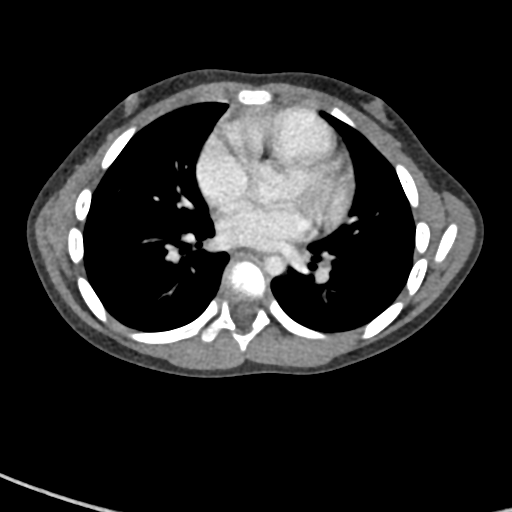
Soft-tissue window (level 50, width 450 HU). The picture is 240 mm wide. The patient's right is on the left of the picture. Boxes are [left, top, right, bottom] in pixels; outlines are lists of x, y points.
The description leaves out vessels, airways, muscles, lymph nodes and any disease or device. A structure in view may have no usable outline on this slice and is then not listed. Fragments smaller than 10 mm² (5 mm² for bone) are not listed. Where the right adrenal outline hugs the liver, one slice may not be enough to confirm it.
Pediatric CT, axial slice, female, 5 years old, with contrast.
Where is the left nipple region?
At [360, 98, 394, 126].
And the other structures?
Spinal canal: [230, 300, 256, 328]
Right lung: outline 207,102 226,106 199,146 193,167 195,185 207,207 213,234 198,239 194,232 183,231 178,239 152,236 145,237 140,243 162,242 163,260 174,266 189,253 197,252 207,255 222,252 227,255 227,261 221,270 215,294 194,319 160,331 131,327 106,308 86,270 84,230 92,197 108,169 141,130 175,110 with a hole 177,183 197,208 194,212 184,208 179,210 175,206 with a hole 178,279 180,284 169,299 164,296 152,303
Left lung: outline 328,116 358,132 387,161 407,199 415,229 411,266 393,300 368,321 337,331 315,329 293,319 272,290 274,279 284,278 293,271 309,279 314,286 323,287 317,297 326,306 328,293 338,293 326,285 334,269 333,262 340,258 325,247 318,251 313,247 342,227 361,220 357,213 351,213 357,187 352,154
Heart: outline 272,106 297,106 318,114 342,143 353,182 349,206 339,224 320,237 284,251 243,247 227,241 217,229 197,175 200,154 216,128 249,111
Esophagus: [232, 248, 261, 258]
Right nipple region: [124, 92, 142, 117]
Bones: [68, 228, 83, 262]; [75, 189, 90, 219]; outline 80,278 84,279 89,284 101,303 105,314 105,320 100,319 86,303 78,285 78,280; outline 131,128 134,128 134,131 121,150 106,167 103,167 102,160 110,146 119,136; outline 213,301 216,303 217,306 216,312 195,334 189,337 167,343 146,343 132,337 133,334 165,332 185,326 198,318; outline 224,302 227,304 229,316 234,324 234,328 231,330 226,327 222,327 216,332 215,336 210,341 205,341 202,339 202,335 221,315 222,304; [229, 261, 265, 296]; outline 260,310 262,310 265,313 269,322 253,336 247,343 245,349 242,350 240,348 239,343 233,335 237,334 244,336 250,333 253,329 252,324; [239, 90, 269, 104]; outline 273,301 275,301 282,311 293,321 305,328 324,336 322,338 309,338 298,335 287,329 270,310 270,305; [331, 108, 353, 125]; outline 398,302 402,304 402,307 397,315 376,334 367,338 364,337 363,336 366,327 380,314; outline 398,165 402,166 408,172 415,184 418,195 418,202 416,206 413,206 411,204 404,191 396,170 396,167; [407, 259, 426, 294]; [416, 222, 429, 252]; [435, 224, 456, 261]
Skin surface: outline 202,69 304,72 355,86 387,104 465,189 481,217 481,247 459,287 427,323 395,345 336,369 310,374 256,373 227,377 194,377 143,367 103,351 70,326 48,296 30,254 27,223 34,201 67,155 122,100 166,78